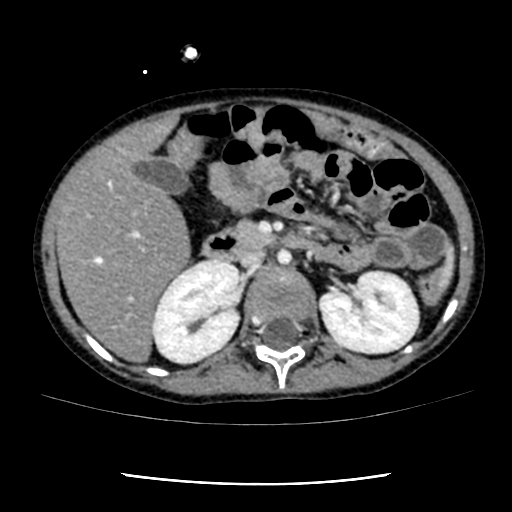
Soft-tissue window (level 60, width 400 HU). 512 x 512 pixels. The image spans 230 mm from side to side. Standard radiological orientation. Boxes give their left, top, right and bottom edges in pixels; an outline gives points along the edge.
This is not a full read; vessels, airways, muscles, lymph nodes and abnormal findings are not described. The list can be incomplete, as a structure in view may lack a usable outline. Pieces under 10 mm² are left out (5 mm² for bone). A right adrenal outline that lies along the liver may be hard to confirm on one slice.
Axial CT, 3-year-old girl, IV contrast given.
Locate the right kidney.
Outline (205, 260) (222, 260) (237, 268) (239, 280) (230, 303) (239, 320) (228, 342) (216, 352) (192, 364) (174, 363) (158, 351) (154, 341) (156, 308) (165, 290) (177, 277).
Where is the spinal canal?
At left=264, top=318, right=296, bottom=351.
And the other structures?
- Liver: outline (174, 113) (179, 114) (179, 119) (166, 138) (151, 153) (135, 157) (128, 170) (135, 182) (169, 196) (176, 203) (191, 249) (185, 265) (163, 288) (155, 302) (147, 360) (132, 363) (99, 341) (79, 317) (60, 272) (56, 223) (72, 185) (98, 155) (138, 126)
- Gallbladder: left=131, top=157, right=189, bottom=194
- Spleen: outline (449, 239) (452, 241) (454, 254) (453, 272) (445, 291) (439, 296) (437, 294) (438, 284) (445, 261)
- Pancreas: outline (242, 217) (256, 221) (257, 224) (255, 229) (257, 231) (274, 235) (277, 237) (276, 239) (256, 249) (255, 245) (245, 240) (236, 233) (224, 229) (225, 227) (233, 227)
- Duodenum: left=202, top=231, right=253, bottom=260; outline (291, 231) (307, 236) (326, 246) (366, 245) (370, 250) (371, 260) (366, 266) (356, 270) (346, 270) (335, 265) (325, 263) (318, 260) (314, 252) (310, 249) (284, 245) (280, 238)
- Small intestine: outline (236, 103) (249, 105) (260, 118) (276, 104) (295, 106) (313, 125) (319, 139) (347, 148) (368, 163) (411, 158) (426, 176) (423, 191) (430, 201) (430, 217) (447, 234) (440, 260) (422, 269) (392, 269) (375, 265) (372, 244) (377, 236) (376, 228) (346, 198) (346, 181) (335, 178) (313, 185) (306, 171) (293, 166) (290, 156) (296, 148) (290, 144) (285, 146) (279, 160) (290, 172) (291, 187) (312, 212) (347, 222) (360, 232) (363, 242) (339, 241) (325, 228) (263, 209) (250, 215) (234, 216) (210, 192) (206, 166) (221, 159) (222, 147) (235, 136) (232, 133) (224, 137) (192, 133) (187, 119) (194, 114) (216, 112)
- Large intestine: outline (185, 123) (187, 125) (186, 130) (188, 133) (193, 135) (201, 135) (208, 138) (208, 144) (203, 156) (197, 165) (189, 173) (187, 173) (184, 168) (166, 151) (167, 143) (174, 136) (176, 130); left=254, top=105, right=269, bottom=116; outline (301, 108) (328, 114) (379, 134) (394, 144) (406, 157) (391, 157) (369, 161) (348, 147) (318, 136) (315, 125); left=416, top=266, right=440, bottom=305
- Left kidney: outline (367, 270) (384, 270) (402, 278) (410, 286) (419, 308) (419, 324) (415, 334) (405, 345) (391, 352) (365, 354) (346, 349) (329, 333) (320, 312) (318, 301) (325, 292) (338, 291) (358, 299) (360, 290) (356, 280)
- Skeleton: outline (87, 336) (92, 338) (102, 347) (109, 354) (111, 360) (102, 357) (95, 351) (88, 342) (86, 337); left=147, top=368, right=167, bottom=376; outline (259, 345) (264, 345) (270, 349) (279, 352) (284, 352) (291, 347) (298, 345) (304, 351) (303, 357) (292, 363) (288, 367) (285, 375) (284, 386) (282, 388) (280, 387) (279, 379) (274, 366) (269, 362) (261, 360) (257, 356) (256, 346); left=443, top=300, right=457, bottom=321
- Outer skin contour: outline (244, 88) (320, 90) (368, 104) (403, 123) (430, 143) (451, 164) (467, 187) (483, 234) (484, 271) (479, 300) (454, 341) (437, 357) (399, 382) (372, 393) (335, 399) (178, 404) (132, 391) (102, 376) (76, 356) (52, 327) (34, 274) (34, 231) (43, 200) (72, 154) (109, 122) (145, 103) (185, 92)